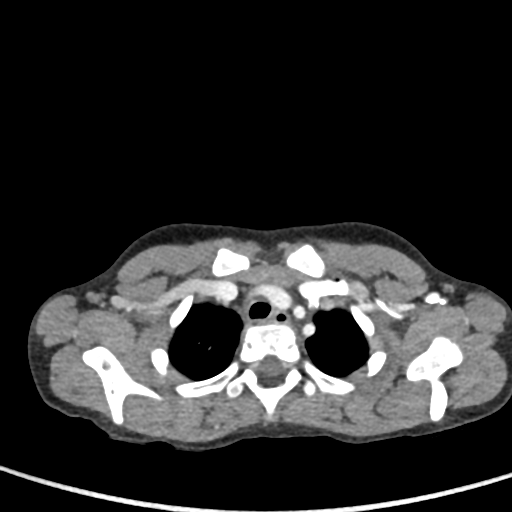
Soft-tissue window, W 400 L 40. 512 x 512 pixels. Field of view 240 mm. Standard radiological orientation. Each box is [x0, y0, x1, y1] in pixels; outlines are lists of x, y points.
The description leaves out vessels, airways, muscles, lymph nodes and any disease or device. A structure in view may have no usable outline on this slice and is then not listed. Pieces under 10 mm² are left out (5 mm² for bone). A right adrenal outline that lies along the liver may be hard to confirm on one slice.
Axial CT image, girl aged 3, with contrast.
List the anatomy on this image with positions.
[{"structure": "spinal canal", "location": ["[258, 356, 284, 387]"]},
{"structure": "right lung", "location": ["outline 201,303 211,303 235,312 241,321 241,330 228,365 211,377 196,380 173,365 169,357 169,345 176,329 190,309"], "area": "9.2 cm²"},
{"structure": "left lung", "location": ["outline 332,310 341,310 353,319 367,346 365,360 344,375 332,375 323,371 312,360 306,348 307,340 316,332 315,316 320,312 330,312"], "area": "6.6 cm²"},
{"structure": "esophagus", "location": ["[269, 311, 290, 323]"]},
{"structure": "bones", "location": ["outline 96,347 103,347 108,350 133,381 151,390 159,399 148,395 129,393 124,397 122,402 122,421 120,423 114,421 101,378 82,357 84,352", "[151, 348, 168, 374]", "[170, 295, 192, 327]", "outline 234,363 237,365 237,369 227,381 228,383 238,378 247,369 253,372 256,377 256,384 263,389 282,386 286,381 287,375 293,369 298,372 300,378 296,384 277,401 271,413 268,412 261,400 244,381 240,383 240,391 233,396 228,394 227,384 219,391 192,397 185,397 176,389 182,384 200,382 212,378", "[212, 248, 249, 276]", "[241, 325, 298, 362]", "[287, 245, 324, 277]", "outline 306,363 308,363 320,372 328,376 351,384 353,388 343,394 323,391 306,370", "[305, 382, 314, 394]", "[351, 306, 373, 335]", "[368, 351, 385, 375]", "outline 437,337 446,338 455,344 462,355 462,359 457,365 449,367 437,378 445,389 447,402 441,417 433,420 430,416 431,382 424,378 410,380 406,373 409,365 425,352"]},
{"structure": "skin surface", "location": ["outline 182,222 249,228 365,222 398,234 444,272 478,284 510,301 510,404 466,427 435,437 403,437 370,443 345,443 314,436 261,438 210,451 186,451 153,442 121,441 49,405 36,387 28,361 28,334 38,309 57,292 100,273 144,234"]}]